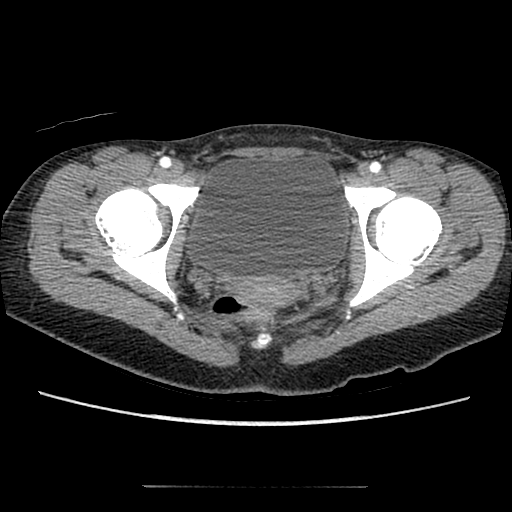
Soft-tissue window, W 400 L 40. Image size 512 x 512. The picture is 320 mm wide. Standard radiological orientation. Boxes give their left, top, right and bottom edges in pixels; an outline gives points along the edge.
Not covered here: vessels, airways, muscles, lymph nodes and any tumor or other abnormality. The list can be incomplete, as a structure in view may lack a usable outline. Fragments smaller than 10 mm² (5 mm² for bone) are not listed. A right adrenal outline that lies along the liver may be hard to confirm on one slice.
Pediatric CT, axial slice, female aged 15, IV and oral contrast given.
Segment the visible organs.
| Label | Position |
|---|---|
| Right proximal femur | outline (128, 189) (147, 195) (152, 200) (161, 222) (161, 233) (154, 245) (146, 251) (134, 255) (122, 255) (115, 251) (101, 235) (96, 222) (96, 213) (102, 202) (111, 194); 13.1 cm² |
| Urinary bladder | outline (296, 157) (322, 158) (339, 183) (349, 222) (341, 262) (327, 271) (307, 272) (292, 278) (257, 275) (227, 278) (193, 265) (187, 255) (187, 244) (199, 191) (210, 170) (229, 160); 66.2 cm² |
| Rectum | outline (224, 294) (237, 296) (267, 308) (275, 312) (275, 318) (269, 325) (264, 327) (226, 323) (216, 320) (211, 317) (206, 308) (214, 297); 6.2 cm² |
| Uterus and cervix | outline (243, 278) (271, 278) (298, 282) (302, 283) (306, 287) (307, 291) (296, 301) (273, 307) (241, 294) (227, 291) (219, 285) (220, 282); 6.8 cm² |
| Left proximal femur | outline (401, 198) (424, 202) (434, 210) (441, 224) (441, 232) (436, 242) (427, 256) (419, 262) (397, 261) (386, 255) (376, 242) (380, 213) (388, 204); 13.1 cm² |
| Other bones | outline (155, 184) (175, 184) (197, 188) (195, 199) (181, 214) (165, 260) (165, 277) (174, 295) (173, 300) (127, 272) (113, 258) (115, 252) (122, 256) (134, 256) (150, 249) (155, 251) (168, 240) (172, 230) (171, 211) (166, 205) (156, 199) (153, 200) (147, 194) (148, 189); left=253, top=332, right=270, bottom=348; outline (348, 186) (384, 188) (392, 192) (393, 199) (389, 203) (386, 201) (370, 210) (365, 226) (367, 241) (374, 249) (378, 248) (386, 256) (397, 262) (415, 263) (417, 265) (406, 277) (356, 305) (352, 305) (351, 300) (361, 287) (366, 270) (366, 258) (358, 214) (346, 197) (345, 189) |
| Skin surface | outline (244, 124) (296, 124) (375, 140) (428, 142) (463, 152) (490, 167) (499, 180) (510, 213) (510, 297) (497, 332) (425, 369) (365, 377) (327, 393) (224, 395) (189, 391) (140, 377) (65, 345) (11, 316) (1, 297) (1, 216) (22, 184) (38, 167) (61, 152) (95, 142) (177, 140) |